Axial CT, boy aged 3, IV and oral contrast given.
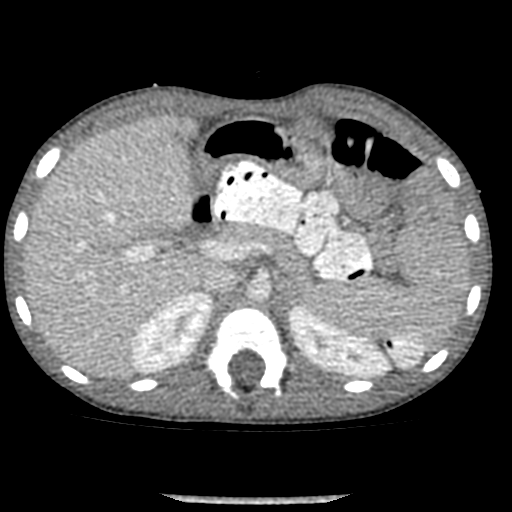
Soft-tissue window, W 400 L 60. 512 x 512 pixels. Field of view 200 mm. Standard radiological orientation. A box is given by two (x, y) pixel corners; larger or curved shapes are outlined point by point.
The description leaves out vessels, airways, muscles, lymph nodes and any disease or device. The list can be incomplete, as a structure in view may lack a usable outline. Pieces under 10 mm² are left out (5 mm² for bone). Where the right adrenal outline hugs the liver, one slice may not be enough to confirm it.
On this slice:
Liver: outline (169, 114) (191, 115) (199, 122) (198, 132) (189, 145) (187, 222) (184, 229) (172, 234) (171, 241) (184, 252) (234, 266) (239, 282) (228, 292) (195, 288) (166, 298) (140, 322) (131, 336) (129, 364) (133, 375) (127, 379) (93, 377) (66, 363) (50, 350) (30, 312) (22, 275) (22, 255) (32, 211) (47, 179) (78, 145) (105, 130); area 52.8 cm²
Right kidney: outline (193, 291) (210, 294) (213, 304) (208, 323) (196, 346) (182, 362) (173, 367) (146, 375) (138, 374) (131, 363) (132, 340) (136, 331) (164, 302); area 7.0 cm²
Duodenum: (189, 184)-(216, 237); area 1.8 cm²
Stomach: outline (239, 116) (279, 120) (315, 142) (325, 156) (323, 178) (316, 185) (301, 187) (255, 159) (234, 157) (219, 166) (210, 187) (204, 186) (194, 165) (196, 145) (211, 126); area 9.5 cm²
Pancreas: outline (231, 222) (261, 226) (284, 234) (309, 267) (314, 286) (306, 291) (299, 290) (277, 266) (272, 256) (274, 250) (267, 243) (254, 240) (235, 243) (216, 241) (214, 238) (216, 232) (222, 226); area 3.7 cm²
Large bowel: outline (237, 159) (252, 160) (305, 191) (328, 189) (339, 204) (338, 225) (347, 232) (365, 236) (373, 261) (373, 273) (353, 282) (319, 276) (287, 232) (241, 220) (219, 222) (214, 209) (216, 179) (225, 162); (380, 332)-(423, 371); area 16.5 cm²
Vertebral canal: (228, 350)-(265, 386)
Small bowel: outline (313, 106) (329, 106) (368, 116) (421, 149) (453, 195) (463, 223) (422, 218) (402, 224) (392, 241) (399, 274) (379, 273) (366, 235) (343, 226) (339, 220) (341, 203) (327, 185) (324, 148) (288, 121) (289, 117); area 20.4 cm²
Left kidney: outline (295, 305) (304, 307) (324, 322) (344, 332) (369, 340) (380, 349) (390, 363) (388, 372) (376, 378) (363, 379) (330, 371) (311, 361) (296, 347) (289, 331) (288, 313); area 6.3 cm²
Spleen: outline (422, 220) (458, 225) (469, 256) (469, 281) (463, 311) (451, 337) (440, 349) (426, 350) (422, 336) (416, 331) (369, 339) (335, 325) (306, 306) (304, 295) (321, 284) (348, 284) (365, 289) (407, 286) (409, 283) (396, 257) (395, 239) (403, 226); area 17.9 cm²
Bone: (13, 212)-(28, 240); (16, 296)-(31, 325); (36, 148)-(59, 177); (62, 366)-(87, 383); (131, 379)-(156, 391); outline (243, 308) (261, 312) (271, 322) (277, 333) (280, 349) (286, 359) (277, 384) (279, 395) (276, 394) (275, 387) (260, 385) (265, 371) (265, 362) (255, 350) (249, 347) (239, 349) (227, 363) (227, 373) (231, 379) (229, 388) (236, 397) (223, 389) (214, 372) (209, 368) (207, 361) (217, 342) (217, 332) (221, 323) (228, 314); (344, 380)-(371, 392); (423, 349)-(447, 371); (437, 158)-(459, 187); (464, 214)-(479, 241); (467, 286)-(480, 314)
Body surface (skin): outline (319, 83) (366, 88) (400, 104) (451, 147) (475, 183) (489, 228) (492, 277) (481, 325) (455, 368) (422, 395) (386, 413) (359, 420) (312, 425) (176, 423) (115, 415) (84, 402) (48, 376) (22, 344) (1, 301) (1, 295) (4, 296) (4, 228) (1, 229) (1, 222) (28, 164) (44, 141) (85, 108) (137, 88) (174, 85) (233, 98) (259, 99)